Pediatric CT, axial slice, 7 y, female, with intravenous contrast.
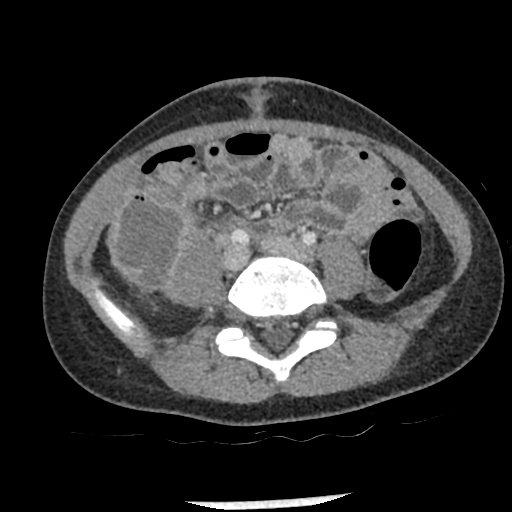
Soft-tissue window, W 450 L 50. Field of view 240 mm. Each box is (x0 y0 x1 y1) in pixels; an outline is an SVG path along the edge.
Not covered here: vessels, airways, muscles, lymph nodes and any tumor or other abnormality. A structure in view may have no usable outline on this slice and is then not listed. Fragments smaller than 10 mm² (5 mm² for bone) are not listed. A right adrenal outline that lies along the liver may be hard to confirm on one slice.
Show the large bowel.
Outline M194 142L202 157L195 170L158 176L145 186V193L153 202L185 210L186 219L179 255L169 281L157 291H140L115 270L108 257L105 235L112 213L128 175L147 155L168 146Z; outline M394 216H405L418 223L423 235L422 256L414 275L400 295L392 301L375 305L366 298L363 291L368 243L374 231Z; area 26.9 cm².
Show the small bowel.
Outline M245 131L304 136L313 140L318 148L329 142L368 148L406 180L423 218L416 219L401 213L391 215L372 230L361 247L344 234L319 229L305 222L255 239L243 227L244 222L279 215L291 199L306 192L285 191L243 209H236L215 197L202 198L185 207L168 205L148 194L146 188L153 180L199 170L204 164L203 149L209 142Z; area 39.0 cm².
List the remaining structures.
- Bone: outline M97 293H100L133 324L129 328V331H124L121 329L107 314L99 302V299L96 295Z; outline M230 327L239 328L242 334L248 338L250 347L269 360H281L294 352L299 346L298 342L307 331L330 330L336 336L328 346L304 355L289 369L288 375L284 380H278L269 368L244 357L226 355L218 349L216 342L217 335L223 329Z; outline M267 257L283 258L307 268L320 283L325 300L321 303H312L294 314L255 316L241 310L229 300L228 294L238 277L251 263Z; (316 321 336 328)
- Body surface (skin): outline M253 76L305 80L359 102L431 154L478 201L501 245L504 290L491 334L480 351L458 371L424 389L350 413L276 425L231 426L116 405L84 389L62 367L46 334L42 290L52 229L65 201L109 148L161 107L202 86Z